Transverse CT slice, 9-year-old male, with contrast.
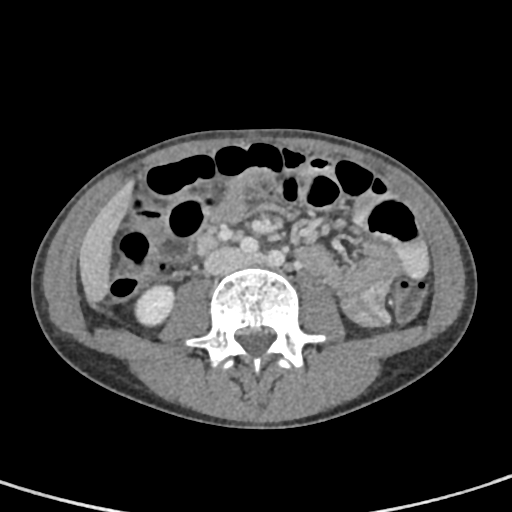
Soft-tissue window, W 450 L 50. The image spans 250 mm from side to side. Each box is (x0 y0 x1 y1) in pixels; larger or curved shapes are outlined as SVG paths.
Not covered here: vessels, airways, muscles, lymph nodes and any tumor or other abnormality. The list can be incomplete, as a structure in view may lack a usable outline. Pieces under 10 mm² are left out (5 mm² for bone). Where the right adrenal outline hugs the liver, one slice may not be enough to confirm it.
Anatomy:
The liver is at outline M131 179L134 183L127 209L111 238L107 291L102 299L94 302L88 298L82 280L80 265L82 246L100 210Z. Small intestine: outline M252 141L351 159L378 174L410 205L425 237L429 267L421 278L399 275L393 280L384 300L391 320L389 325L369 328L355 322L293 254L301 246L322 243L340 267L355 272L365 233L351 221V212L347 209L314 211L301 200H293L284 206L286 218L276 211H265L236 225L211 222L195 239L190 259L181 265H168L156 247L153 234L130 220L139 173L144 168L188 154Z. Large intestine at outline M123 224H132L151 235L155 250L165 262L167 273L163 281L154 283L137 295L114 303L109 296L112 245L117 230Z; (393 277 427 325). The right kidney is at (135 285 174 325). Bones: outline M248 268L267 270L283 277L297 296L299 329L307 335L325 337L322 341H308L302 345L300 366L296 367L287 360L289 367H282L279 361L284 356L280 352H268L277 334L273 328L263 324L238 328L233 337L245 353L228 355L216 365H213L205 347L186 343L211 331V302L221 281Z; (224 360 232 368); (254 358 259 370). The skin surface is at outline M275 129L322 132L378 150L410 169L443 202L469 246L477 283L469 323L447 356L414 382L369 405L318 423L276 429L225 427L172 415L119 395L67 363L40 327L32 302L31 277L38 248L69 200L108 166L165 140L214 130Z.